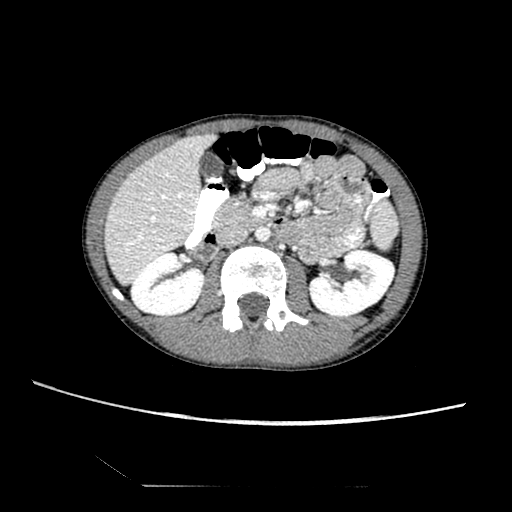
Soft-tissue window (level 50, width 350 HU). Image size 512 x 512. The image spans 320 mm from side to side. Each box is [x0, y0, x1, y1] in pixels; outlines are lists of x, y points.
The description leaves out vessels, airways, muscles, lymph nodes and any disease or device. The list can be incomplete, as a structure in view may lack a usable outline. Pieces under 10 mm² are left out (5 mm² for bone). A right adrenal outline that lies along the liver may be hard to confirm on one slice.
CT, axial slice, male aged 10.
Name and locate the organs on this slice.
Liver at outline 200,135 214,135 215,138 197,158 200,193 191,232 179,245 150,259 130,283 122,283 112,271 105,249 105,221 116,192 147,159 182,139. Gallbladder: outline 204,152 214,154 221,162 222,170 218,175 207,177 201,173 199,168 199,161 200,157. The spleen is at outline 383,197 387,198 391,203 395,210 399,223 399,230 397,235 392,245 386,251 381,251 377,247 372,239 370,232 370,219 372,213 378,201. The pancreas is at outline 231,196 236,196 240,199 239,205 229,215 222,218 217,217 215,215 217,207 226,198. Duodenum: outline 238,209 244,210 255,218 265,219 267,221 254,228 240,222 228,223 215,234 219,248 216,254 210,260 200,261 193,257 190,254 189,250 202,241 214,220 225,220; [271, 216, 287, 235]. Small intestine at outline 346,154 356,155 366,167 365,181 371,195 360,213 365,228 364,239 360,245 340,255 310,259 296,245 278,241 275,237 282,236 296,216 313,218 330,212 314,203 314,190 311,188 305,193 297,190 284,199 260,202 251,195 252,185 272,165 297,168 305,160 316,161 322,157. The large intestine is at outline 220,176 224,180 229,192 214,208 210,218 210,225 198,243 191,247 185,248 183,245 194,231 196,215 203,189 203,179 212,179; outline 262,123 285,126 297,132 330,139 339,145 338,151 336,155 322,155 314,159 305,156 297,166 271,163 258,176 243,181 238,178 232,165 224,163 209,148 224,132 252,128; outline 376,176 384,179 390,189 390,194 388,196 380,195 376,199 371,209 368,222 366,224 363,221 364,210 373,197 370,180. Right kidney: outline 169,253 177,257 177,264 157,281 159,283 190,268 196,268 203,276 203,284 197,299 190,308 181,313 162,315 142,310 132,301 130,291 132,284 149,263. The left kidney is at outline 353,250 373,252 392,262 394,274 385,293 378,301 353,315 332,315 318,309 312,302 309,290 309,284 314,278 323,276 340,291 345,282 352,279 363,281 366,278 363,272 348,269 345,266 344,256. The skeleton is at [112, 289, 122, 299]; outline 249,246 265,248 279,257 286,272 284,291 286,305 292,313 306,319 307,323 288,321 280,331 273,324 273,328 269,330 264,324 268,319 269,298 261,292 249,291 243,293 236,301 241,327 232,332 223,327 222,310 225,297 220,292 222,268 233,252. Outer skin contour at outline 230,113 303,115 333,122 375,144 412,184 427,230 427,253 421,283 398,324 363,354 332,367 297,373 192,365 162,353 138,336 113,311 95,285 84,259 82,222 90,195 103,174 127,151 156,134 201,118.